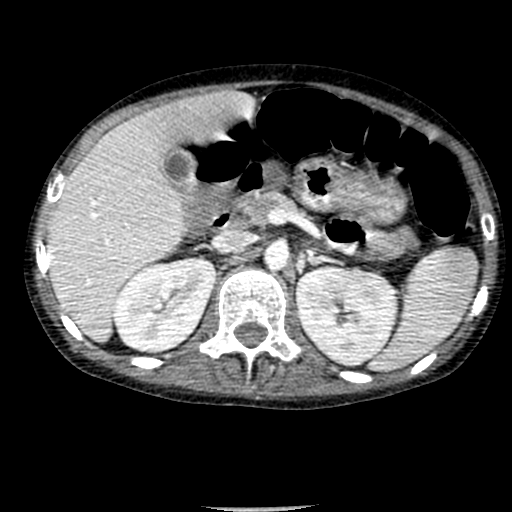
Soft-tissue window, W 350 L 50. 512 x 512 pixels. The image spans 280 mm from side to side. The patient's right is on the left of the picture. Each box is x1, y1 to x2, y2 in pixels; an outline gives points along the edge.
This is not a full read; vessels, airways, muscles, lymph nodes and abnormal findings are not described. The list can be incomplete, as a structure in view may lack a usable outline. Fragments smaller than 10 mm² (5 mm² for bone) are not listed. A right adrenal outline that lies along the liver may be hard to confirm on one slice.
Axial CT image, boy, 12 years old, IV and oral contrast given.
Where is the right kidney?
Outline [189, 257, 206, 258, 215, 268, 211, 290, 192, 332, 180, 343, 158, 352, 140, 351, 125, 344, 115, 326, 114, 310, 126, 282, 146, 267].
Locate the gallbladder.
At x1=163 y1=151 x2=192 y2=181.
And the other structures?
Liver: outline [228, 89, 245, 92, 254, 98, 251, 116, 230, 126, 229, 140, 205, 144, 184, 141, 161, 155, 159, 169, 177, 194, 183, 209, 182, 235, 163, 259, 143, 266, 122, 284, 112, 307, 111, 335, 103, 344, 94, 341, 61, 305, 50, 276, 49, 226, 62, 190, 77, 165, 110, 129, 165, 104]
Large intestine: outline [300, 85, 317, 86, 368, 104, 429, 132, 449, 146, 458, 157, 471, 189, 469, 233, 453, 241, 450, 236, 428, 228, 418, 217, 410, 184, 400, 165, 382, 159, 374, 161, 363, 152, 347, 151, 331, 140, 326, 147, 293, 162, 286, 161, 277, 151, 267, 149, 259, 142, 257, 151, 236, 176, 233, 197, 212, 214, 204, 233, 190, 233, 181, 192, 197, 171, 196, 157, 189, 150, 226, 142, 257, 114, 268, 94]
Duodenum: x1=211 y1=211 x2=230 y2=231; x1=324 y1=218 x2=366 y2=245
Spinal canal: x1=234 y1=322 x2=267 y2=347
Stomach: x1=237 y1=162 x2=263 y2=193; outline [316, 155, 328, 155, 345, 166, 396, 179, 406, 198, 405, 209, 399, 220, 386, 226, 353, 212, 315, 211, 297, 201, 291, 193, 294, 170, 303, 160]
Pancreas: outline [266, 193, 279, 194, 289, 198, 306, 214, 304, 215, 297, 210, 289, 210, 283, 208, 269, 209, 258, 217, 247, 213, 243, 206, 252, 198, 260, 194]
Left kidney: outline [330, 265, 374, 272, 391, 285, 396, 295, 396, 314, 387, 341, 359, 364, 345, 365, 328, 357, 308, 338, 300, 324, 296, 302, 298, 282, 312, 270]
Spleen: outline [454, 244, 468, 247, 477, 260, 475, 285, 460, 321, 436, 345, 410, 363, 390, 371, 371, 370, 367, 366, 369, 362, 386, 348, 396, 334, 403, 292, 412, 270, 428, 253]
Small intestine: x1=367 y1=225 x2=415 y2=260
Skeleton: x1=36 y1=241 x2=48 y2=273; x1=48 y1=174 x2=64 y2=201; x1=61 y1=315 x2=81 y2=339; x1=132 y1=357 x2=161 y2=368; outline [249, 270, 270, 275, 284, 292, 283, 329, 300, 349, 288, 360, 272, 355, 267, 350, 257, 352, 251, 361, 240, 350, 225, 351, 217, 357, 200, 351, 200, 345, 218, 331, 219, 293, 225, 281, 234, 274] with a hole [248, 308, 268, 329, 266, 338, 253, 349, 242, 345, 233, 334, 234, 328, 242, 321]; x1=340 y1=371 x2=370 y2=382; x1=411 y1=354 x2=435 y2=373; x1=470 y1=287 x2=487 y2=315; x1=482 y1=214 x2=493 y2=239
Outer skin contour: outline [262, 63, 329, 66, 389, 83, 441, 114, 464, 136, 481, 159, 501, 211, 507, 252, 506, 274, 497, 308, 485, 333, 469, 356, 448, 375, 387, 397, 323, 409, 282, 410, 184, 403, 141, 393, 85, 373, 57, 350, 42, 328, 24, 281, 24, 239, 40, 189, 68, 143, 103, 110, 148, 84, 195, 70]